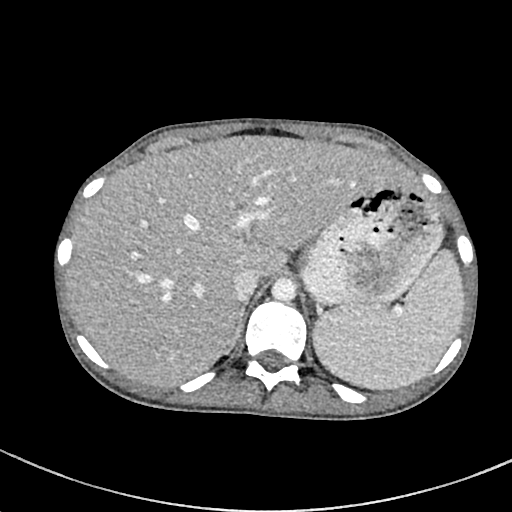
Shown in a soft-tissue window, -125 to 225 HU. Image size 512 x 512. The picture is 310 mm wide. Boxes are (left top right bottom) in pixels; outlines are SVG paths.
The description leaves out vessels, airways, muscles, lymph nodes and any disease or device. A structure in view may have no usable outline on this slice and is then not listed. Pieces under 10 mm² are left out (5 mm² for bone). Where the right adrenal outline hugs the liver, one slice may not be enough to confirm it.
Transverse CT slice, 15 y, girl, with contrast.
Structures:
The liver is at outline M234 136L285 137L391 155L413 172L437 197L441 207L414 191L393 185L372 187L357 193L272 273L253 269L239 273L234 282L239 309L233 330L225 348L200 374L166 388L140 383L121 374L104 359L79 330L66 303L62 276L73 255L75 216L85 200L96 194L125 166L187 143Z; 179.8 cm². Right adrenal gland at outline M243 303H245L246 306L241 321L239 336L230 352L228 354H224L230 346L233 338Z. Spinal canal at (260 350 286 371). Stomach: outline M379 187L407 190L432 203L443 220L444 234L440 245L408 288L389 303L331 306L316 301L306 290L298 271L299 253L353 198Z; 46.2 cm². The spleen is at outline M445 248L452 252L461 275L463 311L453 339L432 368L412 383L387 389L362 387L329 371L313 345L312 330L316 319L329 310L352 304L400 308L434 256Z; 45.3 cm². Bones: (58 239 71 264); outline M78 336H83L86 339L107 365V367H103L97 364L87 356L78 343Z; (83 178 103 197); outline M211 372L213 373L212 378L198 388L192 391H184L182 389L181 386L185 383L201 375Z; outline M268 302H279L293 308L303 319L305 341L303 349L296 360L290 359L275 348L265 349L253 355L248 351L246 332L250 317L260 305Z; outline M252 361L257 362L267 372L270 373H275L284 367L295 365L297 367L296 371L299 380L298 382L294 380H280L270 389H268L258 377L250 376L246 373V370L250 362Z; outline M334 384H339L349 388L365 398L360 402L346 401L336 391L333 386Z; (423 174 441 193); outline M457 339L461 343L457 353L447 365L439 371L435 372L434 371L444 354L451 344Z; (458 236 472 262). Skin surface at outline M226 118H283L369 126L395 140L445 183L475 246L477 306L473 332L463 359L448 380L429 397L392 415L342 421L176 411L143 405L117 395L91 376L76 358L62 329L52 263L60 228L77 191L90 175L153 130L171 124Z.